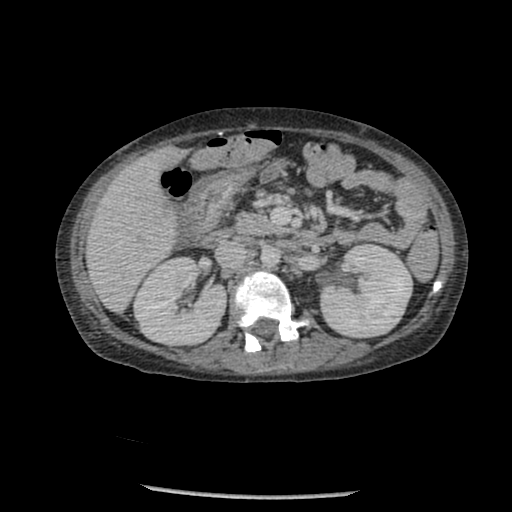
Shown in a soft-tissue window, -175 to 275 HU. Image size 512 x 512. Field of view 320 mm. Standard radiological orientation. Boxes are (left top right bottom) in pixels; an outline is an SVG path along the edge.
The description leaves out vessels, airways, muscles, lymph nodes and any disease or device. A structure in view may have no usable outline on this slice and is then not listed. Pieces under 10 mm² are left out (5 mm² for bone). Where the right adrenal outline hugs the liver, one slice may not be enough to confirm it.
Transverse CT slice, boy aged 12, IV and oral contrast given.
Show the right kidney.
Outline M179 255L192 258L197 265L194 280L178 300L181 307L187 308L210 286L220 285L226 295L225 306L213 332L203 341L185 346L158 343L147 337L140 329L133 311L134 300L147 275L163 261Z.
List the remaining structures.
- Liver: outline M162 146L192 148L181 162L168 165L157 174L159 186L176 216L175 239L172 247L143 275L125 310L115 313L102 302L90 279L88 232L94 214L114 179L129 165Z
- Large intestine: outline M252 128L280 129L285 133V140L279 148L248 163L199 171L195 175L190 191L180 200L173 199L166 193L160 182V174L164 170L187 162L208 138L233 135Z; outline M311 141L319 143H336L343 152L350 153L354 157L356 161L355 167L347 175L335 181L321 186L313 185L308 181L306 176L307 161L303 151L304 144Z; outline M429 221H433L437 225L439 235V260L434 275L428 281L423 282L420 281L412 271L407 261V253L420 229Z
- Small intestine: outline M256 162L260 163L257 172L241 188L231 209L219 224L202 234L194 243L174 249L179 235V219L174 203L186 201L201 178L242 168Z; outline M281 157L287 158L289 164L271 180L264 183H259L258 179L263 168Z; outline M370 169L411 178L429 195L432 204L431 215L403 249H396L371 239L354 241L347 245L338 239L340 226L357 228L380 222L390 230H397L403 225V219L395 207V198L392 195L365 186L351 189L342 186L341 183L353 172Z
- Duodenum: outline M226 227H231L233 229L231 235L216 238L213 242V245L210 248H203L199 246L200 240L206 234Z; outline M329 234H333L335 236V240L325 245L315 243H303L298 241V238L301 237L316 238Z
- Pancreas: outline M240 210H246L257 214L265 215L274 225L290 229L292 231L275 233L270 235H249L240 233L234 227L236 215Z
- Spinal canal: outline M264 317H271L276 321L275 331L270 336L267 337L257 334L254 329V324L259 319Z
- Left kidney: outline M364 243L382 246L395 254L408 269L413 290L393 328L378 336L353 337L337 331L326 322L320 301L330 286L354 292L359 289L368 273L344 258L354 246Z
- Bones: outline M256 272H265L275 276L283 284L287 292L291 305L290 319L295 322L306 321V324L300 325L295 329L297 332L295 339L282 340L278 329L279 321L272 317L261 315L247 326L239 323L246 312L242 305L236 302V293L245 278Z; (245 333 260 352); (434 281 440 291)
- Skin surface: outline M249 106L316 110L367 124L408 146L443 180L463 219L468 250L467 272L453 317L444 334L429 350L402 363L352 377L235 383L141 371L105 359L84 341L62 297L55 260L60 223L74 194L105 159L143 134L195 113Z